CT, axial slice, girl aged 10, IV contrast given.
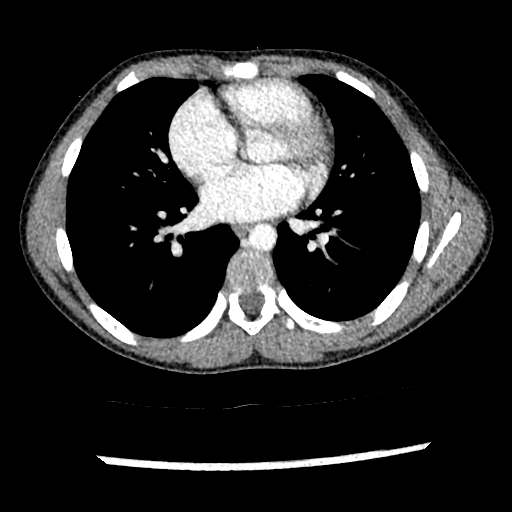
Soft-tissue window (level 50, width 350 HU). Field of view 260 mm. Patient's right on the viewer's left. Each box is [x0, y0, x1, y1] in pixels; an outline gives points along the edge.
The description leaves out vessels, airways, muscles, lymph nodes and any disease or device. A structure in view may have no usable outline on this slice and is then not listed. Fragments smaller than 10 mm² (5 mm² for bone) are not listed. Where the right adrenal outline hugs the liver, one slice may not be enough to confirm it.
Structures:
Right lung at outline 151,78 187,80 195,86 171,116 167,128 168,154 158,145 151,145 149,150 168,169 172,163 197,198 191,208 179,207 181,218 174,223 166,222 168,213 158,209 155,215 159,222 153,227 155,234 151,242 167,243 171,255 181,258 184,255 181,240 185,240 189,232 202,232 221,224 228,226 238,241 225,264 221,286 206,315 190,329 168,337 137,333 96,301 78,276 66,230 68,182 86,137 116,96; about 68.3 cm² on this slice. Heart at outline 266,77 292,79 321,103 334,135 331,171 316,198 297,213 261,221 221,221 211,215 174,161 168,141 170,125 180,106 201,86 215,91 227,82; about 49.5 cm² on this slice. Esophagus at [232, 224, 250, 238]. Spinal canal at [241, 294, 262, 314]. Left lung at outline 312,74 328,76 354,88 382,112 407,153 419,195 419,221 403,271 372,309 350,319 323,319 305,311 288,293 274,264 278,228 282,223 300,238 306,238 305,249 309,254 320,250 329,262 343,271 346,270 344,267 326,249 331,237 365,254 373,253 343,238 340,232 344,230 340,227 329,225 325,228 327,221 322,217 320,207 315,208 310,217 302,216 326,187 336,160 336,132 332,118 319,97 300,79 with a hole 337,207 344,212 332,220 329,214; about 51.9 cm² on this slice. Skeleton at [55, 229, 71, 269]; outline 78,138 81,141 79,151 71,169 66,175 64,175 62,173 63,159 70,145; outline 91,305 100,308 125,327 133,336 135,343 127,343 118,339 110,333 95,318 90,308; [117, 72, 138, 90]; outline 220,293 225,299 225,307 217,323 206,334 196,339 183,341 182,339 208,316 213,309 218,299 218,295; [225, 62, 257, 77]; outline 264,284 266,284 275,293 274,303 278,311 275,312 271,318 256,333 251,335 230,318 228,313 230,309 229,297 231,294 236,293 239,289 237,300 239,307 243,312 243,318 248,322 254,322 262,317 261,309 265,302 265,296 259,287; outline 282,290 285,291 290,300 299,309 310,316 320,320 337,324 340,327 340,329 336,332 322,333 307,329 300,325 280,305 278,301 278,296; [287, 320, 293, 328]; outline 338,72 343,72 365,84 372,91 373,96 372,97 364,93 349,83 340,79 337,76; outline 404,282 407,283 406,292 399,304 383,321 373,324 375,319 375,312 378,307 397,286; outline 413,152 421,158 427,172 428,185 427,189 424,191 420,188 418,184 412,166 411,155; [414, 222, 428, 261]; outline 456,212 460,215 459,227 455,234 443,247 435,261 429,267 428,263 440,243 446,226 451,217. The outer skin contour is at outline 271,48 342,54 367,64 395,83 420,110 483,194 493,225 485,259 467,285 413,331 377,351 326,367 183,373 146,365 108,349 80,330 54,306 34,279 24,258 19,234 20,212 26,189 42,155 80,99 114,67 134,56 175,49.